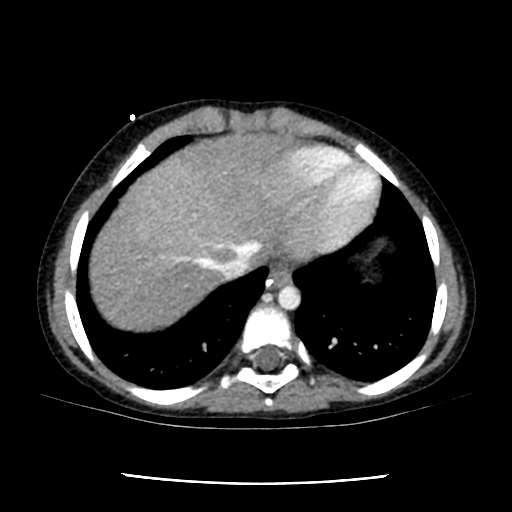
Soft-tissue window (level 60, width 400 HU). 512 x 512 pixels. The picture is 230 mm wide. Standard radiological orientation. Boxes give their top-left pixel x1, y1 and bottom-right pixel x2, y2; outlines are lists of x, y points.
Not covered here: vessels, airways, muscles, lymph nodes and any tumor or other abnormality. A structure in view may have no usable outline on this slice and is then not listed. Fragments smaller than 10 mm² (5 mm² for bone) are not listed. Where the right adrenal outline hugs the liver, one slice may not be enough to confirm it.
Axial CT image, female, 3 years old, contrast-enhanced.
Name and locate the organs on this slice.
Right lung: outline [119, 189, 120, 193, 96, 226, 86, 247, 83, 274, 92, 312, 112, 331, 143, 338, 165, 334, 183, 324, 224, 286, 260, 270, 264, 272, 263, 288, 248, 309, 239, 334, 221, 359, 199, 377, 172, 382, 165, 387, 128, 379, 106, 364, 90, 342, 78, 304, 80, 270, 88, 233, 107, 201] with a hole [204, 339, 208, 341, 206, 354, 198, 350]; outline [179, 138, 185, 138, 186, 140, 174, 149, 166, 153, 154, 163, 136, 173, 138, 168, 163, 144, 172, 139]. The liver is at outline [250, 134, 290, 135, 309, 140, 285, 155, 273, 181, 273, 196, 287, 252, 248, 270, 251, 259, 264, 244, 257, 237, 244, 238, 233, 257, 219, 262, 222, 276, 219, 286, 172, 323, 143, 332, 111, 325, 92, 295, 89, 262, 94, 243, 118, 204, 143, 174, 178, 150, 207, 138]. Spinal canal at x1=256 y1=348 x2=278 y2=370. Esophagus: x1=265 y1=270 x2=291 y2=289. Heart at outline [311, 144, 339, 148, 368, 165, 379, 180, 379, 199, 374, 218, 349, 241, 331, 252, 299, 261, 290, 251, 280, 220, 275, 183, 286, 157, 292, 151]. Left lung: outline [386, 181, 403, 197, 423, 231, 435, 295, 429, 326, 413, 356, 380, 377, 362, 378, 353, 375, 350, 365, 334, 366, 330, 358, 327, 362, 319, 359, 298, 334, 296, 313, 306, 292, 295, 281, 295, 276, 314, 265, 329, 266, 344, 286, 361, 294, 380, 294, 400, 288, 400, 282, 407, 275, 410, 258, 398, 235, 378, 222] with a hole [323, 331, 340, 338, 338, 347, 330, 352, 325, 348, 329, 338, 321, 334]. The skeleton is at outline [66, 292, 69, 292, 75, 301, 79, 318, 93, 358, 92, 359, 86, 355, 72, 333, 65, 307]; outline [85, 212, 87, 212, 87, 224, 83, 240, 81, 243, 79, 256, 75, 268, 73, 270, 71, 268, 69, 259, 71, 241, 77, 223]; outline [140, 144, 143, 145, 149, 152, 149, 154, 123, 178, 114, 185, 112, 185, 115, 177, 122, 166]; x1=130 y1=388 x2=201 y2=404; outline [289, 364, 292, 364, 296, 367, 297, 375, 272, 392, 265, 392, 250, 383, 235, 378, 243, 368, 249, 368, 255, 374, 258, 375, 279, 375]; x1=242 y1=308 x2=290 y2=352; x1=298 y1=343 x2=308 y2=362; outline [359, 144, 368, 149, 390, 170, 398, 183, 397, 185, 378, 172, 356, 151, 356, 147]; outline [422, 355, 424, 355, 425, 357, 418, 368, 409, 377, 395, 387, 387, 391, 373, 395, 368, 395, 359, 391, 360, 389, 374, 384, 395, 373]; x1=423 y1=216 x2=439 y2=264; x1=432 y1=284 x2=447 y2=333. Outer skin contour: outline [196, 99, 289, 101, 328, 110, 376, 133, 419, 170, 443, 203, 462, 238, 475, 286, 475, 311, 467, 343, 457, 361, 441, 378, 390, 403, 314, 418, 292, 421, 189, 420, 141, 413, 111, 403, 78, 381, 60, 364, 40, 324, 37, 280, 42, 251, 64, 199, 91, 158, 128, 121, 163, 106].